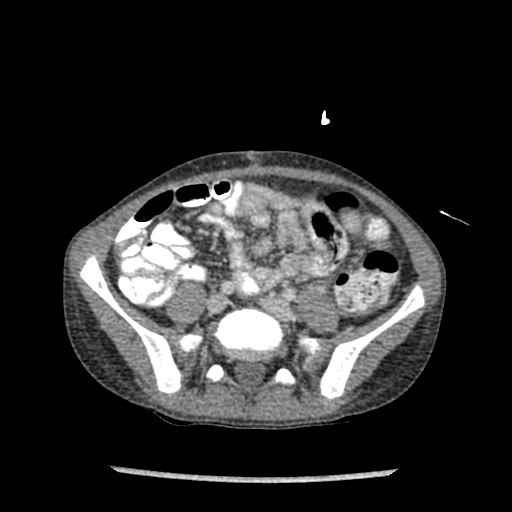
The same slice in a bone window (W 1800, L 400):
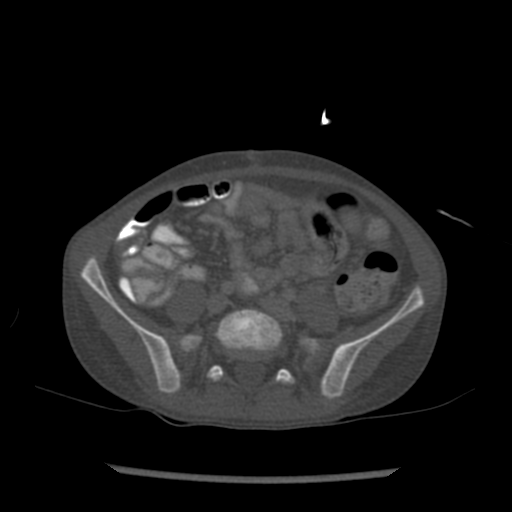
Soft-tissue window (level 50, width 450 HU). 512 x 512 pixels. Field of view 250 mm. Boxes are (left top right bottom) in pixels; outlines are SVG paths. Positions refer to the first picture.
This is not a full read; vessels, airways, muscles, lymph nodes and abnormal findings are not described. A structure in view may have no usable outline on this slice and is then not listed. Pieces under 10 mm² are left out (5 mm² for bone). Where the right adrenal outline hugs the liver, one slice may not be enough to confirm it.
Axial CT, male aged 6, IV and oral contrast given.
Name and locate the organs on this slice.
Large bowel: outline M223 179H236L232 190L227 195L211 197L197 205L169 211L150 226L148 236L136 252L126 255L121 260L115 257L113 245L120 226L146 200L171 188Z; (118 275 135 303); outline M328 191H344L349 193L355 198L358 203V207L327 208L324 204L323 195Z; outline M368 214L389 222L401 270L393 296L386 306L362 315L344 317L336 307L332 278L337 272L354 269L362 260L366 252L364 219Z. Small bowel: outline M163 220H168L189 240L207 273L203 281L184 280L164 303L147 306L138 301L132 281L122 271L121 264L142 248L153 227Z; outline M239 181L262 184L295 197L318 198L328 211L357 210L361 217L360 236L349 238L343 262L325 276L293 277L245 298L233 279L224 237L218 229L198 220L214 202L227 199Z. Bone: outline M92 256L95 257L107 289L117 304L135 322L162 336L167 342L173 362L180 374V386L174 392L168 393L159 390L150 356L141 336L124 317L80 276L82 268Z; (180 334 201 350); (207 365 223 381); outline M243 309L257 310L271 316L278 323L281 330V337L276 346L263 350L249 347L240 349L236 347H226L220 342L216 332L221 320L228 314Z; (275 368 294 383); (301 338 317 352); outline M416 286L422 291L423 305L380 332L359 351L349 371L341 395L332 398L323 395L320 386L321 380L335 349L341 343L362 337L386 322L403 305Z. Body surface (skin): outline M236 150H287L338 164L378 188L400 206L437 249L445 271V300L435 343L419 376L390 403L333 423L311 427L236 429L196 425L159 415L119 397L101 385L80 362L68 336L62 301L64 258L76 233L165 172L201 156Z.